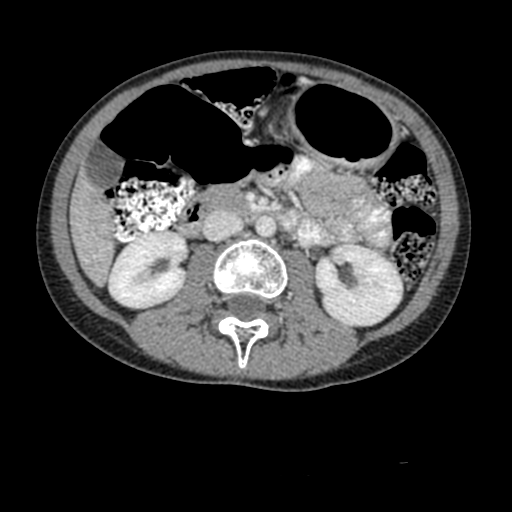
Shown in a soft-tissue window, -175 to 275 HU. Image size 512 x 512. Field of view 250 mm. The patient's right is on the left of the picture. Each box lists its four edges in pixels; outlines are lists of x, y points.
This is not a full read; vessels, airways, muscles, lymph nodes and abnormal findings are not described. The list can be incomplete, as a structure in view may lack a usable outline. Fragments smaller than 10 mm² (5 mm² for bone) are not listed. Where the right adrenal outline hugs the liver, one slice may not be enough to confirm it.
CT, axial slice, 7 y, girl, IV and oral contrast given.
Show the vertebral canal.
At left=228, top=294, right=264, bottom=319.
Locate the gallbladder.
At left=87, top=143, right=119, bottom=184.
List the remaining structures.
- Liver: outline (81, 173) (87, 174) (92, 179) (108, 214) (111, 262) (100, 286) (91, 280) (80, 264) (70, 234) (69, 212) (73, 183) (75, 177)
- Large bowel: outline (244, 67) (282, 69) (296, 81) (285, 103) (282, 128) (297, 143) (298, 153) (281, 167) (266, 173) (205, 184) (183, 208) (172, 227) (149, 229) (127, 243) (117, 244) (107, 191) (119, 180) (124, 159) (103, 141) (101, 131) (133, 100) (151, 88); outline (403, 135) (412, 137) (429, 161) (438, 210) (435, 247) (422, 273) (409, 289) (389, 253) (394, 241) (390, 212) (380, 202) (371, 184) (373, 171) (388, 157)
- Right kidney: outline (157, 230) (178, 234) (187, 243) (186, 258) (181, 263) (181, 287) (172, 297) (157, 305) (145, 308) (128, 307) (121, 303) (109, 288) (114, 263) (135, 239)
- Duodenum: left=180, top=200, right=203, bottom=234; left=245, top=214, right=253, bottom=224
- Pancreas: left=201, top=184, right=250, bottom=214
- Small bowel: outline (301, 154) (316, 159) (331, 170) (346, 170) (363, 177) (388, 213) (389, 235) (385, 251) (359, 240) (331, 246) (312, 244) (304, 248) (281, 229) (273, 210) (254, 208) (247, 193) (248, 187) (283, 169)
- Stomach: outline (323, 82) (355, 90) (373, 100) (388, 114) (395, 135) (383, 155) (368, 161) (347, 161) (318, 153) (303, 142) (292, 123) (294, 104) (305, 89)
- Left kidney: outline (343, 244) (358, 244) (382, 254) (401, 283) (401, 293) (395, 304) (369, 325) (346, 324) (322, 305) (322, 295) (317, 283) (317, 261)
- Bone: outline (247, 240) (263, 242) (281, 258) (285, 266) (287, 280) (277, 295) (265, 297) (250, 291) (226, 293) (217, 287) (214, 281) (214, 269) (220, 253) (232, 244) (236, 245); outline (231, 316) (243, 322) (250, 322) (255, 319) (261, 319) (268, 325) (267, 334) (264, 337) (258, 337) (251, 345) (244, 367) (240, 367) (238, 364) (238, 351) (233, 338) (229, 334) (222, 333) (218, 327) (221, 320)
- Body surface (skin): outline (236, 50) (309, 54) (375, 76) (409, 96) (429, 115) (457, 160) (467, 191) (471, 223) (463, 281) (449, 313) (434, 335) (417, 352) (390, 369) (358, 381) (310, 391) (273, 391) (169, 379) (130, 367) (89, 343) (63, 318) (46, 289) (36, 249) (38, 204) (48, 168) (71, 128) (104, 95) (139, 74) (199, 54)